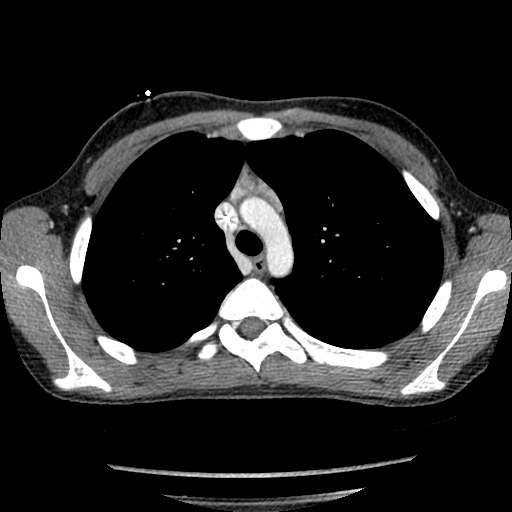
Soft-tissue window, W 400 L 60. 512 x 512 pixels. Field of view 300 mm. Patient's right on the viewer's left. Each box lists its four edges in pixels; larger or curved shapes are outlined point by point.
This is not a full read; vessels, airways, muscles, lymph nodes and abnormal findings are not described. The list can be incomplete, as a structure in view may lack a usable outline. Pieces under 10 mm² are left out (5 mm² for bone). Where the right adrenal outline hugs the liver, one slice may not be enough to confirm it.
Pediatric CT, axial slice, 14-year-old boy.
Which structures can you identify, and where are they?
Right lung: outline (185, 132) (199, 134) (208, 140) (221, 138) (239, 143) (239, 172) (229, 192) (214, 208) (213, 220) (223, 233) (225, 249) (241, 278) (224, 295) (207, 325) (174, 347) (147, 351) (118, 339) (102, 326) (84, 292) (84, 264) (96, 217) (123, 174) (152, 147)
Spinal canal: left=238, top=315, right=265, bottom=338
Left lung: outline (323, 130) (348, 134) (385, 160) (435, 223) (441, 240) (439, 282) (421, 318) (404, 335) (376, 347) (342, 347) (311, 335) (293, 317) (276, 292) (275, 282) (290, 276) (294, 270) (296, 255) (292, 234) (282, 200) (250, 166) (246, 148) (252, 142) (282, 140) (291, 136) (303, 139)
Esophagus: left=252, top=257, right=265, bottom=274
Skeleton: outline (22, 265) (34, 267) (42, 275) (47, 305) (59, 333) (69, 348) (109, 386) (110, 389) (108, 391) (94, 385) (64, 388) (56, 383) (55, 381) (57, 379) (64, 378) (69, 373) (68, 355) (51, 326) (47, 316) (46, 307) (40, 295) (34, 289) (27, 286) (23, 287) (18, 283) (16, 273) (18, 268); outline (88, 219) (91, 223) (91, 228) (83, 259) (80, 278) (76, 282) (74, 281) (70, 271) (70, 255) (72, 252) (76, 235) (83, 223); outline (102, 336) (128, 346) (132, 351) (134, 362) (125, 363) (110, 355) (100, 344) (99, 338); left=191, top=325, right=215, bottom=339; left=199, top=345, right=215, bottom=358; outline (274, 323) (277, 323) (283, 333) (303, 350) (306, 357) (305, 361) (298, 363) (276, 350) (264, 357) (257, 370) (245, 358) (231, 352) (220, 340) (219, 332) (225, 324) (232, 327) (242, 339) (253, 341) (269, 325); left=220, top=278, right=282, bottom=320; left=238, top=118, right=280, bottom=139; outline (286, 318) (288, 318) (301, 331) (320, 342) (347, 350) (378, 352) (384, 359) (379, 364) (369, 368) (331, 365) (326, 362) (320, 363) (313, 358) (287, 328) (284, 324); outline (491, 270) (501, 270) (504, 272) (506, 275) (506, 283) (502, 289) (488, 292) (479, 300) (475, 305) (464, 330) (442, 356) (437, 366) (436, 377) (440, 382) (443, 383) (443, 386) (435, 389) (421, 391) (417, 390) (412, 393) (403, 393) (402, 390) (443, 352) (452, 341) (472, 306) (482, 277) (485, 273); outline (404, 173) (408, 173) (412, 176) (428, 191) (437, 204) (439, 210) (437, 217) (433, 217) (414, 195) (405, 179); outline (447, 282) (450, 284) (450, 296) (447, 301) (445, 309) (438, 320) (429, 329) (424, 330) (424, 315) (439, 289)
Outer skin contour: outline (177, 90) (249, 100) (306, 96) (363, 98) (388, 106) (415, 123) (432, 140) (466, 186) (495, 202) (510, 215) (510, 300) (489, 359) (481, 372) (448, 399) (415, 407) (317, 398) (185, 399) (105, 405) (60, 399) (43, 389) (20, 355) (1, 299) (1, 214) (18, 199) (57, 179) (92, 134) (119, 109) (149, 96)